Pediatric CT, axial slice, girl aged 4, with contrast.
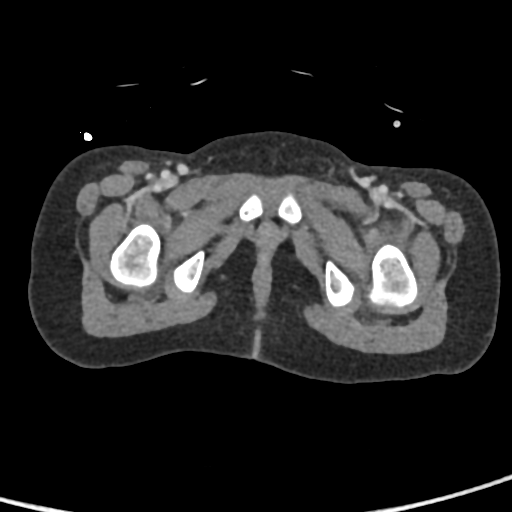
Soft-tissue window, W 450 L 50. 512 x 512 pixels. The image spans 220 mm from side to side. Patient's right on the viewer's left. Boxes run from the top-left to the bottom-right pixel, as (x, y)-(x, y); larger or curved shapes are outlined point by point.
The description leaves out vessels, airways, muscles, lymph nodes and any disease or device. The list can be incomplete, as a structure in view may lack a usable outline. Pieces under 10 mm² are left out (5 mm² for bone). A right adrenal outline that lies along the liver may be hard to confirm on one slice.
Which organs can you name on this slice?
Upper right femur and upper left femur.
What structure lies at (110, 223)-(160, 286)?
Upper right femur.
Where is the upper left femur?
At (368, 244)-(417, 307); area 4.6 cm².
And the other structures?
Remaining bones: (174, 251)-(203, 292); (240, 195)-(262, 220); (278, 196)-(301, 223); (326, 261)-(353, 306)
Body surface (skin): outline (246, 132) (299, 134) (330, 144) (361, 162) (386, 167) (435, 168) (450, 172) (470, 184) (491, 217) (501, 274) (495, 328) (481, 356) (469, 367) (445, 375) (373, 383) (336, 383) (212, 353) (173, 353) (119, 367) (86, 367) (59, 355) (36, 326) (28, 299) (28, 278) (38, 215) (60, 171) (79, 154) (100, 146) (127, 144) (162, 151) (191, 152) (219, 138)